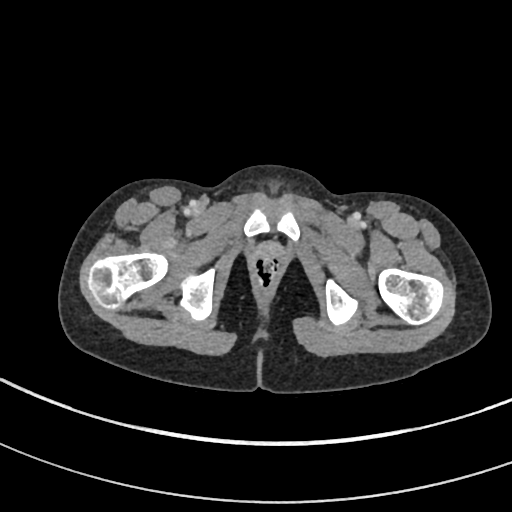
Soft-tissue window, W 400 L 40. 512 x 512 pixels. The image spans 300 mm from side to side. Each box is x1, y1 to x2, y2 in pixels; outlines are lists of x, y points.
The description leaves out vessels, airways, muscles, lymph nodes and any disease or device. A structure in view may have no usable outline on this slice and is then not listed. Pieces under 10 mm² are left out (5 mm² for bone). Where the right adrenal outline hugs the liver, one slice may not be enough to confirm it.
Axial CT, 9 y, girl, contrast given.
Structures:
The upper right femur is at outline [139, 253, 156, 253, 164, 256, 167, 264, 165, 275, 152, 285, 128, 296, 122, 305, 115, 309, 108, 309, 100, 305, 88, 286, 88, 275, 92, 264, 104, 257]; area 10.7 cm². Rectum at x1=252 y1=256 x2=283 y2=292; area 2.9 cm². The upper left femur is at outline [388, 268, 397, 268, 429, 276, 440, 282, 444, 292, 443, 302, 438, 311, 427, 322, 418, 325, 408, 323, 383, 299, 379, 290, 378, 277, 381, 271]; area 9.4 cm². Remaining bones: x1=181 y1=270 x2=213 y2=319; x1=244 y1=210 x2=269 y2=235; x1=278 y1=213 x2=299 y2=239; x1=326 y1=280 x2=357 y2=324. The body surface (skin) is at outline [263, 164, 301, 170, 334, 192, 407, 194, 437, 208, 465, 238, 485, 275, 491, 316, 483, 337, 461, 355, 405, 379, 327, 393, 228, 392, 165, 383, 110, 365, 81, 351, 70, 341, 58, 312, 62, 270, 78, 231, 104, 199, 137, 180, 168, 178, 211, 185, 244, 168].